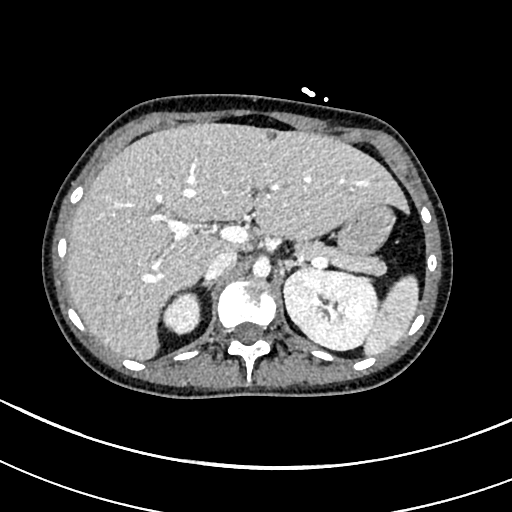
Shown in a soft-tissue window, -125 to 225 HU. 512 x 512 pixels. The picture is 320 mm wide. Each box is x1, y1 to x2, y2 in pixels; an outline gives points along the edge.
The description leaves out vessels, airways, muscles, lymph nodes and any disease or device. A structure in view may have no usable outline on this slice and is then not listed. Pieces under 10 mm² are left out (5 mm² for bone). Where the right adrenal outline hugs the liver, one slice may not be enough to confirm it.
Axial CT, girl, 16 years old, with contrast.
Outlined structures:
The spinal canal is at x1=234 y1=321 x2=261 y2=343. Liver at outline [192, 124, 235, 124, 303, 131, 341, 141, 370, 157, 391, 176, 405, 198, 409, 213, 391, 203, 376, 203, 314, 237, 296, 240, 263, 235, 246, 251, 216, 253, 194, 283, 174, 291, 162, 304, 155, 329, 158, 350, 147, 360, 137, 360, 100, 343, 76, 312, 66, 278, 70, 226, 87, 189, 115, 155, 149, 134]. Spleen at outline [407, 275, 413, 276, 418, 286, 417, 304, 413, 317, 405, 332, 397, 340, 384, 350, 368, 356, 363, 350, 363, 345, 378, 311, 390, 289, 402, 277]. Stomach at x1=337 y1=206 x2=395 y2=253. Pancreas: outline [311, 240, 321, 241, 327, 246, 334, 246, 351, 254, 377, 256, 385, 263, 387, 268, 386, 271, 385, 273, 376, 276, 368, 273, 346, 270, 331, 264, 323, 255, 316, 255, 311, 259, 306, 260, 296, 253, 294, 250, 294, 245, 297, 242]. Right adrenal gland at x1=200 y1=280 x2=216 y2=290. Left adrenal gland: outline [278, 258, 296, 260, 311, 265, 294, 265, 289, 270, 285, 271, 282, 279, 277, 262]. Right kidney at x1=162 y1=292 x2=201 y2=335. Left kidney at outline [301, 268, 353, 274, 373, 286, 378, 307, 360, 345, 347, 350, 330, 349, 311, 339, 292, 320, 286, 308, 283, 288, 287, 278]. The skeleton is at x1=58 y1=240 x2=65 y2=255; x1=68 y1=310 x2=82 y2=328; x1=70 y1=188 x2=81 y2=202; x1=124 y1=360 x2=143 y2=369; x1=177 y1=352 x2=195 y2=359; x1=218 y1=282 x2=275 y2=327; outline [259, 340, 263, 340, 266, 342, 269, 346, 269, 350, 266, 353, 259, 355, 254, 360, 251, 371, 248, 374, 245, 360, 239, 354, 230, 353, 228, 349, 231, 343, 234, 341, 249, 346]; x1=314 y1=351 x2=330 y2=359; x1=355 y1=358 x2=374 y2=369; x1=410 y1=316 x2=423 y2=333; x1=422 y1=208 x2=430 y2=221; x1=428 y1=256 x2=435 y2=269. The outer skin contour is at outline [178, 94, 255, 94, 324, 107, 335, 106, 382, 120, 409, 145, 443, 207, 451, 237, 453, 276, 449, 298, 435, 332, 400, 373, 371, 389, 342, 395, 272, 397, 243, 394, 175, 399, 142, 393, 109, 381, 87, 365, 70, 346, 54, 318, 42, 279, 42, 242, 54, 199, 72, 167, 109, 124, 137, 104].